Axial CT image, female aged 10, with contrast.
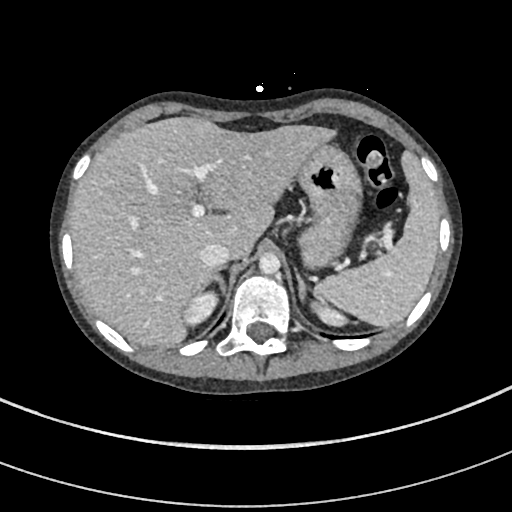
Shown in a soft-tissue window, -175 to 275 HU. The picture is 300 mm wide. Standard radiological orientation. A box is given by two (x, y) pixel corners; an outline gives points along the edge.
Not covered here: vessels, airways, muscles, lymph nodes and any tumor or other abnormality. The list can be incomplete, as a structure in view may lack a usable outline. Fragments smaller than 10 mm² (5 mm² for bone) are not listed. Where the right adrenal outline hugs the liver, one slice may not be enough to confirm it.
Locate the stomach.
Outline (325, 145) (340, 149) (349, 158) (362, 185) (362, 198) (355, 225) (342, 254) (324, 267) (314, 269) (305, 264) (297, 246) (298, 236) (313, 219) (313, 209) (296, 179) (296, 173) (314, 151).
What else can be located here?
Liver: outline (175, 117) (200, 118) (220, 128) (244, 133) (290, 125) (323, 127) (336, 133) (311, 152) (297, 168) (275, 204) (271, 222) (249, 253) (213, 273) (186, 301) (180, 311) (185, 331) (183, 338) (170, 345) (138, 346) (87, 311) (73, 278) (74, 250) (68, 221) (75, 187) (99, 150) (124, 132)
Right kidney: (182, 290)-(218, 326)
Right adrenal gland: (202, 273)-(225, 294)
Spinal canal: (251, 325)-(272, 340)
Left adrenal gland: (294, 268)-(306, 299)
Left kidney: outline (312, 301) (316, 301) (332, 310) (343, 314) (348, 319) (348, 322) (340, 327) (325, 324) (310, 309) (309, 304)
Spleen: outline (406, 150) (416, 155) (435, 194) (437, 250) (425, 289) (410, 311) (393, 323) (372, 325) (325, 300) (317, 294) (316, 288) (330, 276) (388, 254) (403, 235) (410, 207) (409, 182) (402, 165) (402, 154)
Large intestine: outline (368, 134) (376, 134) (383, 139) (387, 148) (389, 162) (394, 173) (390, 183) (398, 188) (397, 199) (389, 207) (382, 210) (378, 210) (374, 206) (374, 198) (378, 190) (370, 184) (364, 168) (355, 160) (352, 153) (354, 143) (359, 138)
Bones: (62, 234)-(72, 268); (74, 156)-(89, 178); outline (97, 321) (104, 323) (119, 334) (132, 350) (125, 351) (107, 339) (98, 329) (96, 325); (180, 340)-(206, 355); outline (253, 277) (272, 280) (285, 291) (288, 308) (287, 329) (285, 332) (281, 332) (273, 325) (257, 319) (246, 326) (245, 332) (258, 345) (270, 338) (282, 340) (285, 349) (262, 355) (251, 350) (240, 350) (229, 355) (222, 355) (216, 348) (232, 330) (234, 299) (237, 289) (246, 280); (334, 339)-(369, 350); outline (427, 293) (430, 294) (430, 299) (427, 306) (421, 315) (410, 325) (408, 325) (407, 320) (409, 315) (417, 303); (422, 158)-(437, 180); (439, 219)-(449, 249)
Skin surface: outline (318, 88) (337, 88) (362, 94) (394, 112) (433, 149) (453, 183) (463, 226) (461, 249) (447, 296) (427, 328) (406, 349) (378, 367) (324, 387) (286, 393) (205, 395) (183, 391) (133, 373) (103, 353) (70, 314) (60, 292) (50, 254) (52, 204) (62, 173) (76, 149) (115, 114) (160, 92) (180, 90) (236, 101) (250, 98) (270, 101)